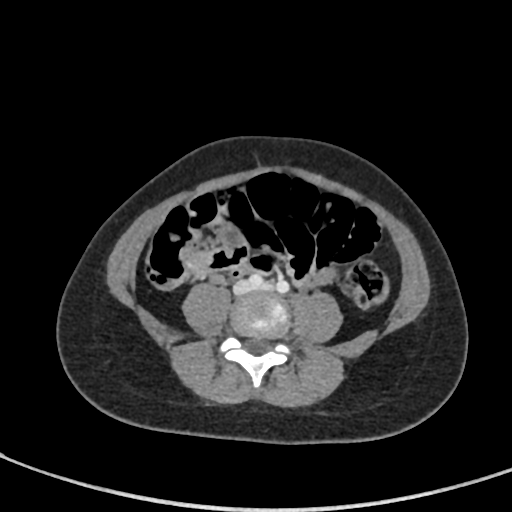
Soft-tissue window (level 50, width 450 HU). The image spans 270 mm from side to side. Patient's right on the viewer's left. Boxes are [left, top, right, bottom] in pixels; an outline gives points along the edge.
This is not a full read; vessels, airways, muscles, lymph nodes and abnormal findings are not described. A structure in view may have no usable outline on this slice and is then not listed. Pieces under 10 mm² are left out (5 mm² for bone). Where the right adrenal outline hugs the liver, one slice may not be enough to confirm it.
CT, axial slice, female, 4 years old, contrast given.
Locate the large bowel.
Outline 177,204 183,205 188,213 187,229 192,235 178,254 179,259 189,272 189,276 173,289 162,290 155,287 147,278 145,258 154,231 167,212; outline 268,172 294,176 317,188 319,198 309,219 305,221 292,215 286,215 274,220 256,219 242,227 234,223 229,213 230,198 239,192 248,180; outline 365,259 373,261 387,274 389,279 389,293 387,298 379,306 369,311 362,309 341,290 341,283 348,269 356,262; area 22.9 cm².
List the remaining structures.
Small bowel: outline 238,184 242,184 241,188 229,196 226,207 232,223 240,229 257,221 274,222 288,216 307,222 316,211 322,193 333,192 375,212 382,228 379,245 373,253 351,264 343,277 332,285 296,288 278,265 270,274 255,272 232,285 228,282 213,284 205,275 192,274 180,257 182,250 194,238 185,202 205,192 with a hole 205,227 213,230 223,241 220,247 210,251 200,248; area 35.8 cm²
Bone: outline 228,338 234,338 237,340 240,344 238,348 239,349 242,349 255,357 262,356 271,351 277,354 279,352 275,348 278,345 283,345 287,348 288,351 280,351 279,353 283,354 286,357 286,360 283,363 270,366 262,375 259,385 255,386 251,375 240,363 226,358 226,352 221,349 221,346; [254, 321, 266, 327]; [273, 305, 282, 316]
Body surface (skin): outline 242,135 309,138 345,148 391,177 431,224 447,253 461,293 467,321 467,354 463,372 451,395 419,424 389,437 358,443 272,444 207,438 149,430 119,421 89,403 70,381 56,342 58,308 66,284 97,230 135,191 188,152 215,140